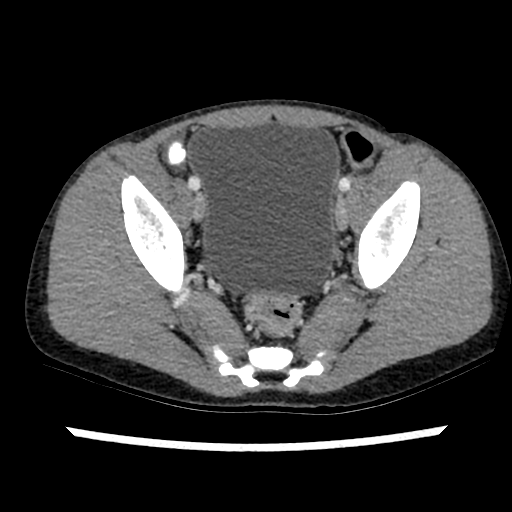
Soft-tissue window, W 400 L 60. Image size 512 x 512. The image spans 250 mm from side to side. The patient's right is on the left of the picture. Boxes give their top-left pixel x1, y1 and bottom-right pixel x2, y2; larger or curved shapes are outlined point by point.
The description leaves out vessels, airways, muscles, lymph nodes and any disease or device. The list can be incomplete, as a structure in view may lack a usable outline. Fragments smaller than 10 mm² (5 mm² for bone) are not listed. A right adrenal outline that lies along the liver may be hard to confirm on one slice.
Axial CT image, 8 y, male, contrast-enhanced.
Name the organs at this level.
Small intestine, large intestine, urinary bladder and rectum.
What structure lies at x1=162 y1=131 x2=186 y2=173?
Small intestine.
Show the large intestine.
At x1=340 y1=128 x2=377 y2=173.
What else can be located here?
- Urinary bladder: outline [267, 124, 320, 128, 327, 131, 337, 145, 340, 163, 333, 190, 335, 249, 325, 281, 313, 297, 267, 287, 234, 294, 204, 265, 207, 196, 200, 178, 190, 167, 189, 139, 198, 130, 209, 126, 237, 129]
- Rectum: x1=244 y1=290 x2=301 y2=337
- Bones: outline [131, 175, 158, 201, 181, 234, 184, 269, 179, 291, 169, 290, 156, 281, 130, 243, 124, 223, 121, 185, 124, 179]; outline [215, 347, 217, 347, 227, 356, 227, 361, 236, 369, 248, 365, 251, 362, 248, 352, 254, 348, 281, 347, 290, 351, 292, 357, 290, 361, 280, 369, 262, 369, 255, 366, 252, 377, 258, 382, 258, 384, 249, 387, 245, 385, 235, 374, 222, 375, 220, 373, 219, 367, 222, 362, 219, 361, 214, 355]; outline [314, 360, 317, 360, 323, 367, 323, 370, 320, 374, 302, 376, 293, 386, 287, 386, 283, 383, 284, 380, 289, 376, 289, 371, 291, 369, 305, 368]; outline [405, 181, 415, 182, 420, 189, 419, 214, 412, 244, 395, 271, 382, 284, 369, 288, 363, 281, 357, 263, 361, 233, 380, 206]
- Skin surface: outline [267, 98, 314, 101, 358, 112, 388, 128, 424, 140, 462, 170, 483, 200, 510, 260, 510, 300, 488, 352, 460, 369, 403, 393, 360, 405, 321, 408, 215, 407, 183, 403, 118, 385, 45, 355, 35, 345, 27, 328, 26, 286, 42, 226, 73, 171, 95, 150, 133, 130, 206, 106]